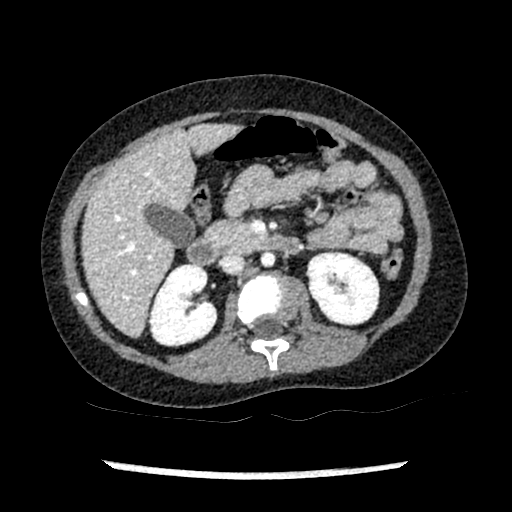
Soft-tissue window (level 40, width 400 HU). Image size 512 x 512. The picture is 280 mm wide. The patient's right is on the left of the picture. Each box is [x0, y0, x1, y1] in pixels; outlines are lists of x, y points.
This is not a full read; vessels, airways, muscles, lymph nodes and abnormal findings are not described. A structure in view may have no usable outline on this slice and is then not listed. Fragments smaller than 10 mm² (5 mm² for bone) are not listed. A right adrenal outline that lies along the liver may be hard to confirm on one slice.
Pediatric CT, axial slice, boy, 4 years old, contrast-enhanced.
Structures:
- Vertebral canal: [254, 317, 281, 340]
- Liver: outline 201,123 240,126 207,152 190,151 195,172 188,199 182,208 158,197 142,205 140,218 143,225 173,247 173,257 149,300 141,333 134,338 104,315 88,286 82,251 86,212 97,186 117,163 177,128 187,130
- Gallbladder: [142, 199, 194, 247]
- Pancreas: [206, 219, 260, 254]
- Duodenum: [187, 234, 220, 266]; [258, 236, 299, 251]
- Small bowel: outline 343,160 356,163 369,160 381,185 401,198 403,212 399,223 404,235 397,243 388,241 389,251 384,255 342,247 306,248 307,234 329,223 339,211 342,187 328,192 307,189 297,199 281,201 266,208 251,208 237,217 223,213 223,200 231,184 254,163 271,168 280,178 296,171 323,171
- Large bowel: [190, 183, 211, 227]; outline 265,114 289,116 311,128 322,126 346,141 345,153 330,164 325,164 317,154 235,163 218,163 211,158 210,153 214,148; [380, 248, 404, 280]
- Right kidney: outline 181,264 191,264 205,271 206,283 201,294 215,308 216,319 212,328 204,336 191,343 178,346 163,345 153,337 150,330 152,305 167,276
- Left kidney: outline 324,251 338,251 354,256 365,263 375,275 379,288 378,303 373,314 365,322 350,325 331,321 312,297 307,279 307,265 315,255
- Bone: [76, 292, 87, 305]; [237, 276, 281, 323]; outline 278,338 286,341 288,343 288,348 284,351 281,351 278,354 276,360 276,369 273,370 270,369 270,365 266,356 261,352 254,351 251,348 251,345 252,342 258,339 271,341
- Body surface (skin): outline 252,74 292,76 346,92 388,117 418,146 443,187 463,245 467,292 461,316 448,340 430,359 413,371 383,384 355,389 283,389 203,409 163,407 131,399 96,380 76,361 52,319 40,257 42,230 52,195 77,148 118,112 149,96 187,83